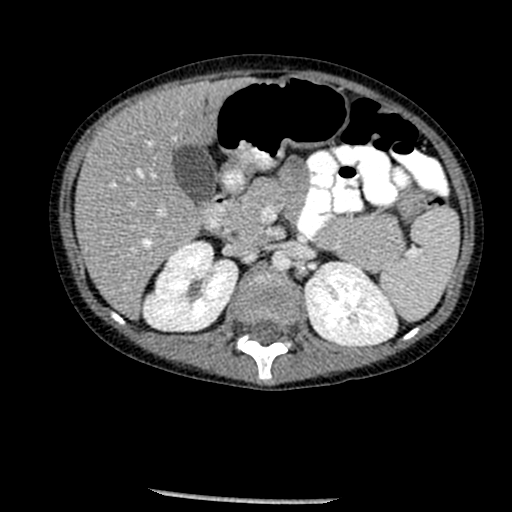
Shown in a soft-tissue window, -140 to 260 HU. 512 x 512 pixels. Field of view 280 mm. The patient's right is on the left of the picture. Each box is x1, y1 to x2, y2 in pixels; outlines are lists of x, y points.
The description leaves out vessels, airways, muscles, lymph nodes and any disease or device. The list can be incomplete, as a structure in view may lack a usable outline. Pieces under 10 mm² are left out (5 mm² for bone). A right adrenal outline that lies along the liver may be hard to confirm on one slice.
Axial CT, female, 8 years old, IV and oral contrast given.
Outlined structures:
- Spinal canal: outline [258, 321, 271, 321, 276, 325, 277, 335, 270, 342, 262, 343, 256, 341, 253, 338, 251, 328]
- Liver: outline [236, 78, 257, 79, 222, 101, 213, 139, 207, 144, 185, 143, 171, 152, 173, 178, 195, 205, 201, 223, 196, 234, 169, 254, 151, 274, 142, 292, 136, 321, 105, 298, 82, 256, 74, 209, 86, 149, 109, 118, 147, 96, 185, 83]; 63.5 cm²
- Gallbladder: outline [183, 146, 201, 146, 206, 150, 213, 161, 216, 170, 215, 189, 213, 194, 205, 200, 195, 199, 188, 194, 179, 183, 173, 171, 172, 155, 175, 150]; 5.7 cm²
- Spleen: outline [437, 207, 449, 207, 457, 214, 457, 257, 435, 305, 422, 318, 410, 322, 393, 307, 380, 284, 380, 277, 398, 261, 421, 247, 411, 239, 412, 223, 420, 214]; 16.7 cm²
- Stomach: outline [286, 77, 324, 84, 344, 96, 347, 118, 339, 131, 321, 142, 288, 141, 275, 157, 248, 147, 238, 150, 223, 148, 217, 135, 223, 101, 254, 82]; 23.4 cm²
- Pancreas: outline [259, 178, 268, 178, 279, 182, 285, 190, 285, 196, 275, 215, 263, 228, 254, 247, 247, 253, 239, 255, 228, 248, 228, 241, 242, 211, 248, 189]; outline [378, 213, 387, 213, 396, 219, 404, 245, 400, 257, 380, 271, 370, 271, 330, 250, 321, 251, 316, 248, 315, 237, 328, 219]; 18.9 cm²
- Duodenum: outline [227, 165, 237, 165, 242, 167, 247, 172, 248, 178, 241, 192, 240, 203, 235, 220, 227, 230, 214, 231, 207, 225, 205, 214, 219, 187, 220, 171]; 5.5 cm²
- Small intestine: outline [338, 143, 364, 145, 393, 154, 418, 151, 439, 161, 450, 185, 446, 189, 436, 189, 411, 181, 402, 189, 392, 208, 371, 207, 359, 213, 335, 214, 318, 226, 316, 234, 303, 233, 289, 219, 291, 193, 286, 175, 297, 160]; 26.9 cm²
- Large intestine: outline [360, 96, 373, 98, 411, 119, 420, 130, 422, 144, 410, 152, 398, 152, 379, 149, 370, 144, 344, 142, 342, 134, 351, 103]; outline [411, 183, 427, 190, 445, 193, 448, 202, 446, 204, 433, 205, 427, 207, 420, 211, 408, 223, 405, 223, 398, 212, 397, 206, 401, 195, 409, 187]; 12.8 cm²
- Right kidney: outline [197, 240, 211, 244, 215, 261, 229, 259, 237, 267, 234, 285, 221, 311, 211, 324, 195, 330, 168, 332, 148, 325, 143, 316, 146, 294, 154, 291, 155, 280, 171, 255]; 18.1 cm²
- Left kidney: outline [330, 262, 355, 266, 382, 291, 397, 320, 397, 329, 391, 337, 373, 345, 353, 346, 327, 340, 315, 331, 307, 312, 305, 286, 321, 266]; 17.6 cm²
- Bones: x1=112 y1=313 x2=123 y2=323; outline [244, 336, 247, 336, 249, 340, 256, 342, 264, 348, 277, 342, 282, 343, 287, 348, 287, 351, 276, 355, 272, 360, 269, 369, 271, 376, 268, 379, 261, 379, 259, 377, 258, 365, 254, 358, 250, 354, 238, 348, 237, 343]; x1=404 y1=328 x2=418 y2=339
- Skin surface: outline [236, 54, 313, 58, 370, 76, 398, 91, 427, 113, 465, 158, 475, 179, 483, 215, 479, 268, 471, 295, 458, 321, 436, 346, 414, 362, 380, 375, 321, 387, 283, 391, 246, 389, 183, 377, 132, 359, 98, 337, 72, 305, 58, 273, 49, 225, 54, 173, 72, 134, 98, 107, 139, 82, 185, 64]